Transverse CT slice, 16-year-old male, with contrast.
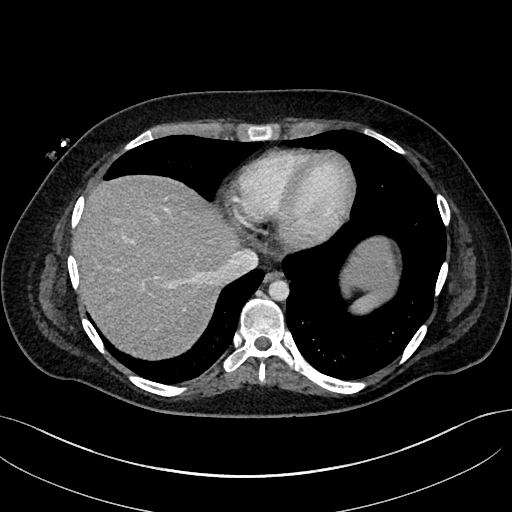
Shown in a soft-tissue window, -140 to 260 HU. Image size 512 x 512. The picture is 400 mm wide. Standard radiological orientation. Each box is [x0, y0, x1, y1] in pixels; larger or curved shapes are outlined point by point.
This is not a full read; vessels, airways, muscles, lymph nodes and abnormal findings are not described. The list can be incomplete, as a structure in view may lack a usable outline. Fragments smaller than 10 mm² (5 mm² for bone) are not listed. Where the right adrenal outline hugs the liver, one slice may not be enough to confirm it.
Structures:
Liver at outline 132,175 165,177 187,186 221,211 258,259 253,269 221,288 211,316 196,340 181,353 165,359 135,357 115,346 89,314 81,290 77,236 88,198 101,181; outline 375,236 383,236 389,242 397,269 397,286 395,288 390,286 377,287 369,291 354,287 351,296 345,298 339,284 340,273 355,247 364,240; about 159.7 cm² on this slice. Right lung at outline 167,136 196,136 229,142 258,142 260,145 227,172 209,199 183,181 167,175 127,173 106,178 109,168 122,155 147,142; outline 253,270 260,270 263,278 243,302 231,340 223,352 198,375 173,383 154,381 137,373 111,353 109,346 136,360 146,362 170,360 185,354 206,331 222,291; about 57.5 cm² on this slice. Heart: outline 271,145 333,150 348,161 355,178 355,192 347,220 323,243 288,255 271,253 250,241 235,224 224,200 224,188 231,172 247,158; about 68.7 cm² on this slice. The spinal canal is at [255, 337, 269, 349]. The esophagus is at [263, 271, 283, 282]. The left lung is at outline 333,130 369,136 402,157 435,197 445,230 445,255 437,272 431,311 398,355 372,373 354,379 342,379 319,371 298,348 286,321 286,301 292,281 284,272 282,263 293,254 331,240 351,219 358,193 352,163 343,153 331,147 305,147 288,142 with a hole 372,233 391,235 400,244 404,254 402,282 391,302 369,316 353,318 343,311 335,272 348,250; about 130.8 cm² on this slice. The spleen is at outline 380,288 392,288 394,289 394,293 387,300 367,313 353,313 350,311 350,305 353,302 369,292; about 4.2 cm² on this slice. Skeleton: [67, 256, 79, 288]; [72, 197, 84, 226]; outline 83,319 87,320 90,323 101,340 103,348 102,352 96,347 84,329 82,324; outline 148,131 150,132 152,138 151,139 146,140 133,147 126,147 130,142; outline 131,376 142,378 159,384 184,389 175,395 160,395 137,386 130,379; outline 258,298 269,300 277,306 281,313 283,330 290,334 299,354 309,366 326,376 344,382 361,383 363,387 353,393 331,391 303,374 301,367 296,370 278,355 248,356 236,368 227,371 224,362 246,342 240,331 242,312 248,302 with a hole 260,335 267,336 272,343 265,351 258,350 253,344; [234, 334, 240, 345]; [248, 126, 271, 139]; [259, 364, 264, 380]; outline 365,128 372,130 377,134 392,141 400,147 403,152 402,153 396,151 378,138 365,133; outline 422,326 425,326 426,330 421,341 412,353 401,362 404,350; outline 444,263 447,264 447,273 439,292 436,294 436,283 442,265; [437, 195, 449, 224]. Outer skin contour: outline 295,88 343,90 394,104 432,126 463,159 510,233 511,240 510,314 489,354 470,367 424,377 368,405 302,417 199,417 162,413 133,405 79,381 53,377 39,369 20,348 1,309 1,256 22,213 68,148 113,114 153,98 186,92.